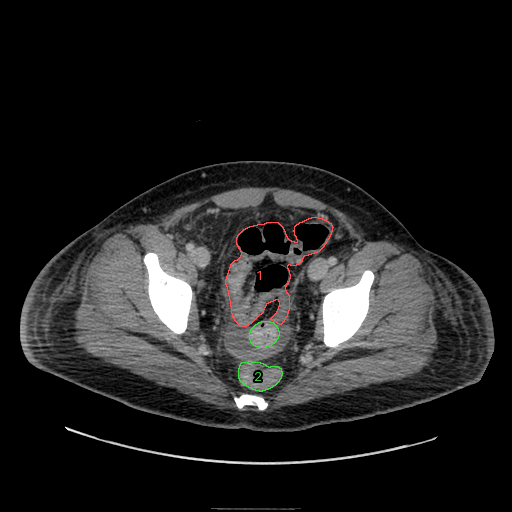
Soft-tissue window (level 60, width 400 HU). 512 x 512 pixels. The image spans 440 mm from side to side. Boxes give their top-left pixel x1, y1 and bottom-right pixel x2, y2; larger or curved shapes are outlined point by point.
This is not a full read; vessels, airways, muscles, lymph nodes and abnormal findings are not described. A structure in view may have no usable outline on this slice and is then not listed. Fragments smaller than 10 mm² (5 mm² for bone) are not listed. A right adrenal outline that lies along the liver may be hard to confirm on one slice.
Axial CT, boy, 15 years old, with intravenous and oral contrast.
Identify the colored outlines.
1: large intestine
2: rectum
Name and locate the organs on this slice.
Large intestine: outline [311, 217, 331, 223, 332, 231, 319, 251, 305, 255, 296, 265, 287, 266, 290, 278, 285, 289, 289, 295, 289, 310, 284, 321, 279, 324, 270, 319, 279, 305, 276, 299, 267, 303, 263, 312, 251, 323, 239, 325, 232, 317, 225, 284, 230, 264, 241, 254, 236, 244, 237, 235, 249, 226, 278, 222, 287, 237, 296, 242, 294, 226]
Rectum: x1=238 y1=361 x2=282 y2=391; x1=249 y1=321 x2=279 y2=347
Bones: outline [148, 253, 154, 253, 158, 257, 160, 267, 168, 275, 183, 280, 191, 288, 192, 298, 187, 324, 181, 333, 172, 331, 158, 317, 151, 305, 148, 293, 149, 277, 144, 263, 144, 257]; x1=234 y1=395 x2=267 y2=409; outline [366, 270, 369, 270, 374, 277, 369, 290, 368, 310, 363, 321, 354, 334, 345, 341, 334, 347, 326, 345, 324, 342, 322, 312, 324, 298, 335, 289, 355, 285]
Skin surface: outline [242, 160, 305, 164, 337, 174, 383, 205, 422, 246, 465, 271, 482, 291, 493, 324, 493, 349, 479, 378, 431, 401, 363, 419, 326, 423, 297, 431, 255, 431, 207, 427, 141, 411, 43, 371, 26, 358, 20, 343, 22, 306, 34, 279, 56, 253, 150, 188, 196, 168]